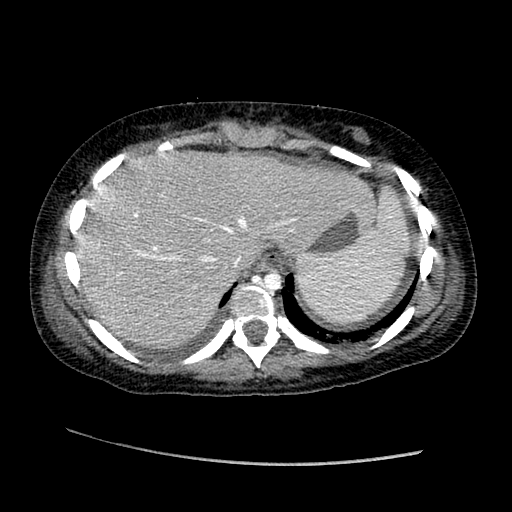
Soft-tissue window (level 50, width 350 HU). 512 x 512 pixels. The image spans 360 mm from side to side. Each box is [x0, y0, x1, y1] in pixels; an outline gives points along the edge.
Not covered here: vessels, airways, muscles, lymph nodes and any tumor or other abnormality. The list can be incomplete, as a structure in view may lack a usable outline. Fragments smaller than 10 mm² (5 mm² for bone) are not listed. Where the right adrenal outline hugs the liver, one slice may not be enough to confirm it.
Pediatric CT, axial slice, 12-year-old female, IV contrast given.
Structures:
The spinal canal is at outline 252,319 261,320 267,326 267,332 265,336 259,341 249,341 242,331 243,326. Left lung at outline 289,275 293,280 293,296 297,304 310,320 325,331 325,334 322,337 316,337 302,332 289,320 286,315 282,298 282,289 285,285 286,278; [346, 330, 366, 340]; outline 407,294 410,295 409,300 394,321 389,325 377,329 375,328 374,327 376,324 392,311. Esophagus at outline 270,253 275,253 280,257 282,265 279,269 267,270 264,268 262,260 266,255. Right breast at outline 166,104 173,104 181,113 181,123 176,130 136,141 118,149 92,173 84,174 77,169 72,157 77,149 94,134 125,116. The left breast is at outline 337,110 348,110 370,116 402,132 411,138 419,148 419,159 410,164 397,163 331,141 324,135 323,125 326,118. Liver: outline 179,150 214,153 267,151 339,163 370,187 376,202 375,219 360,234 357,219 349,212 304,249 293,253 268,249 239,274 221,297 209,324 195,338 165,348 139,345 115,331 90,303 80,269 81,233 97,190 114,170 142,156. The spleen is at outline 385,187 394,190 407,223 408,251 401,280 390,297 367,317 353,323 328,321 304,300 296,261 300,256 326,255 354,244 375,224 380,193. Skeleton: outline 68,252 76,256 78,263 80,276 76,284 74,284 70,280 67,275 67,270 65,268 65,255; outline 79,200 85,200 87,203 85,206 85,213 82,222 75,230 76,232 73,233 69,226 69,217 72,208; outline 90,320 95,320 98,322 114,338 120,342 122,347 131,354 137,361 134,362 126,359 104,344 91,328 89,323; outline 121,154 124,156 119,165 102,180 94,184 93,177 98,170 111,159; [159, 142, 172, 150]; outline 254,286 263,290 272,303 272,315 276,319 279,316 286,318 298,332 322,346 326,351 324,353 311,352 296,346 282,329 277,326 276,331 279,337 262,358 258,367 236,345 232,338 236,332 233,329 221,345 210,355 195,362 187,361 196,352 206,346 216,336 224,323 230,319 242,324 242,331 249,350 252,348 265,349 268,346 266,336 269,333 269,327 264,320 260,319 260,316 264,316 269,312 268,302 263,293 252,288; [239, 316, 251, 321]; outline 334,146 363,158 369,163 369,165 359,165 334,155 330,151; outline 408,308 413,308 414,311 409,321 403,328 386,342 377,347 374,347 373,346 380,340 386,330; outline 395,168 403,170 415,180 419,186 419,193 412,192 409,194 407,192; outline 422,206 426,208 430,213 428,222 431,227 431,230 426,236 426,241 426,239 422,237 422,232 417,219 416,211; outline 426,246 432,248 437,254 434,256 432,260 432,266 429,273 425,276 424,279 422,279 419,264 421,255 425,251. Outer skin contour at outline 221,101 311,104 357,112 403,131 433,157 449,181 463,212 477,274 473,314 465,331 449,349 428,361 342,387 295,395 231,397 131,393 76,371 52,354 40,337 32,315 30,249 40,207 62,166 83,142 124,116 167,104.